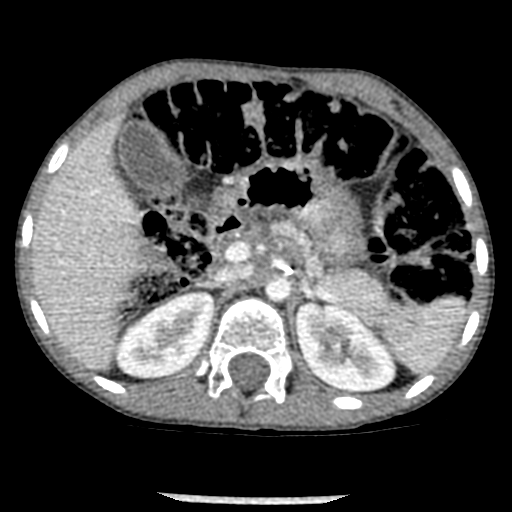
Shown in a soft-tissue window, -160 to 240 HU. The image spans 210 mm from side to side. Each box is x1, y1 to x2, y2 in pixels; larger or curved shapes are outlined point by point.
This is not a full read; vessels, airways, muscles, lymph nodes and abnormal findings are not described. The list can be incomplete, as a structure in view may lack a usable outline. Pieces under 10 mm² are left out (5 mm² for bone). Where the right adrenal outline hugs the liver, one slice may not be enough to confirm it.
Axial CT image, 6-year-old male, IV and oral contrast given.
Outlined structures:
Spinal canal: outline [243, 353, 255, 354, 261, 357, 267, 364, 268, 373, 263, 383, 258, 387, 252, 389, 244, 389, 240, 387, 232, 378, 229, 370, 230, 362, 236, 356]
Liver: outline [119, 114, 123, 117, 113, 142, 115, 167, 134, 206, 137, 226, 149, 245, 151, 256, 129, 285, 111, 362, 101, 370, 74, 358, 52, 331, 36, 292, 33, 242, 42, 202, 61, 167, 92, 129]
Gallbladder: outline [135, 120, 151, 125, 168, 142, 183, 172, 183, 181, 180, 185, 167, 189, 148, 188, 138, 184, 128, 174, 120, 158, 118, 142, 123, 127]
Spleen: outline [446, 296, 457, 296, 465, 304, 465, 314, 457, 338, 438, 364, 422, 373, 412, 372, 396, 358, 380, 330]
Stomach: outline [288, 159, 316, 163, 353, 195, 366, 232, 365, 250, 359, 260, 347, 264, 325, 263, 309, 232, 297, 218, 289, 214, 258, 213, 250, 206, 245, 192, 247, 172, 265, 162]
Pancreas: outline [273, 219, 285, 220, 300, 226, 308, 235, 315, 253, 325, 267, 344, 272, 364, 272, 372, 276, 400, 306, 400, 314, 379, 327, 372, 327, 329, 297, 316, 286, 308, 273, 306, 260, 299, 247, 287, 235, 266, 226, 266, 223]
Duodenum: outline [230, 184, 235, 184, 243, 190, 245, 201, 251, 211, 251, 217, 245, 226, 222, 247, 217, 247, 212, 242, 211, 237, 211, 201, 219, 189]
Small intestine: outline [371, 234, 375, 234, 382, 241, 389, 252, 389, 261, 387, 266, 385, 269, 381, 271, 373, 269, 366, 259, 368, 238]
Large intestine: outline [185, 77, 305, 84, 368, 106, 407, 131, 444, 172, 465, 215, 474, 254, 475, 283, 471, 299, 467, 301, 460, 295, 448, 293, 420, 305, 409, 306, 390, 291, 386, 275, 392, 253, 376, 224, 377, 203, 384, 185, 382, 179, 350, 182, 315, 157, 306, 155, 269, 157, 233, 175, 218, 175, 184, 161, 151, 123, 125, 116, 149, 92]; outline [156, 195, 175, 195, 207, 213, 215, 261, 206, 275, 181, 293, 153, 307, 132, 310, 129, 307, 132, 287, 155, 258, 136, 207, 140, 200]
Left adrenal gland: x1=292 y1=291 x2=305 y2=310
Right kidney: outline [199, 292, 207, 292, 212, 296, 213, 312, 207, 335, 196, 356, 181, 369, 157, 377, 136, 377, 124, 372, 117, 362, 117, 350, 130, 326, 170, 300]
Left kidney: outline [305, 303, 341, 308, 373, 334, 393, 360, 394, 374, 388, 383, 372, 391, 354, 392, 334, 387, 318, 377, 302, 355, 296, 332, 296, 313]
Skeleton: x1=22 y1=215 x2=32 y2=246; x1=31 y1=300 x2=48 y2=333; x1=48 y1=145 x2=67 y2=172; x1=94 y1=376 x2=124 y2=393; x1=197 y1=361 x2=207 y2=375; outline [248, 299, 267, 304, 281, 319, 284, 347, 291, 367, 284, 379, 284, 399, 280, 403, 271, 395, 256, 399, 261, 394, 269, 394, 265, 383, 271, 368, 262, 355, 253, 351, 243, 351, 232, 356, 227, 363, 231, 385, 216, 397, 209, 394, 209, 376, 212, 371, 210, 351, 222, 317, 233, 305]; x1=333 y1=396 x2=361 y2=409; x1=406 y1=375 x2=433 y2=398; x1=452 y1=168 x2=471 y2=205; x1=462 y1=312 x2=479 y2=344; x1=476 y1=239 x2=487 y2=274
Outer skin contour: outline [171, 59, 362, 70, 401, 90, 443, 131, 465, 163, 481, 200, 493, 252, 494, 291, 487, 325, 475, 353, 461, 374, 441, 394, 400, 417, 335, 434, 176, 426, 142, 421, 111, 409, 72, 383, 48, 359, 26, 323, 15, 282, 16, 227, 28, 189, 55, 141, 96, 100, 135, 72]